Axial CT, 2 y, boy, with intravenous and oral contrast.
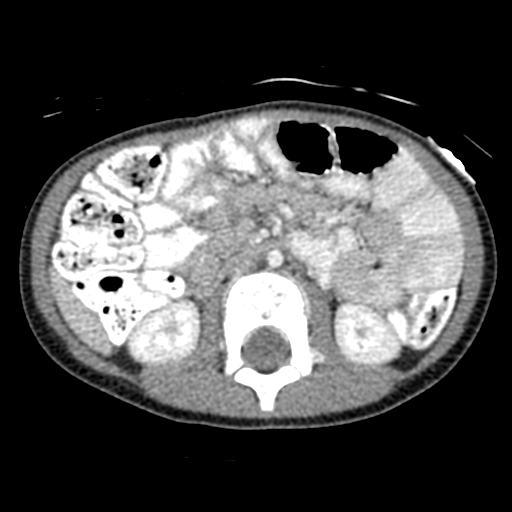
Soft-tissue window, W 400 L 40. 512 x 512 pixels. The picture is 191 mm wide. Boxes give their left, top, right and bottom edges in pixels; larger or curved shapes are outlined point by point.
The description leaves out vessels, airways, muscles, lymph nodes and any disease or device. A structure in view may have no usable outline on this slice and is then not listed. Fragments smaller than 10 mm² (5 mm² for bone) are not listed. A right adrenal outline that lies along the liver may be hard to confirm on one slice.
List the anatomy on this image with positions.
Liver: outline (49, 266) (65, 282) (75, 298) (84, 305) (100, 323) (111, 348) (109, 357) (98, 353) (82, 341) (65, 321) (52, 292) (48, 271). The duodenum is at outline (280, 238) (284, 238) (286, 240) (286, 248) (272, 249) (260, 255) (238, 261) (226, 271) (207, 296) (195, 296) (195, 290) (203, 276) (210, 267) (228, 251) (238, 246) (258, 244) (269, 239). Small intestine: outline (244, 116) (275, 118) (272, 143) (287, 168) (306, 181) (321, 180) (333, 174) (373, 179) (407, 150) (444, 192) (460, 220) (465, 242) (460, 281) (450, 285) (410, 288) (382, 312) (368, 303) (338, 300) (315, 283) (291, 253) (285, 235) (295, 210) (287, 202) (279, 203) (247, 241) (230, 247) (217, 257) (193, 284) (178, 271) (142, 268) (146, 256) (145, 231) (135, 207) (153, 202) (158, 195) (170, 159) (167, 147). Large intestine at outline (138, 145) (160, 145) (168, 157) (155, 196) (133, 206) (143, 230) (144, 254) (139, 269) (179, 274) (187, 289) (178, 298) (144, 315) (125, 342) (116, 345) (97, 316) (52, 263) (51, 253) (64, 204) (84, 175) (110, 154); outline (282, 118) (372, 128) (397, 140) (401, 150) (374, 176) (332, 172) (322, 177) (305, 178) (290, 168) (274, 141) (276, 125); outline (451, 286) (457, 288) (455, 303) (436, 339) (423, 350) (405, 347) (386, 316) (387, 309) (412, 290). The right kidney is at outline (181, 299) (193, 301) (198, 309) (199, 334) (194, 350) (185, 357) (160, 365) (144, 365) (133, 359) (126, 345) (135, 327) (151, 313). Left kidney: outline (345, 301) (373, 308) (391, 325) (400, 345) (400, 352) (395, 358) (379, 365) (362, 365) (351, 363) (343, 357) (334, 336) (334, 317) (338, 305). Skeleton at outline (262, 272) (276, 274) (292, 282) (299, 290) (304, 301) (307, 344) (314, 354) (309, 373) (283, 385) (277, 391) (270, 410) (263, 410) (256, 391) (236, 381) (234, 376) (245, 367) (268, 375) (289, 365) (292, 350) (284, 333) (273, 325) (260, 325) (251, 330) (240, 346) (242, 364) (231, 373) (226, 372) (228, 352) (224, 321) (229, 291) (235, 279). The outer skin contour is at outline (270, 100) (325, 102) (374, 114) (432, 139) (465, 167) (479, 192) (492, 228) (496, 278) (483, 323) (461, 359) (431, 387) (388, 411) (352, 423) (305, 429) (241, 430) (173, 421) (116, 399) (65, 371) (50, 358) (34, 336) (24, 312) (19, 285) (23, 228) (30, 208) (48, 178) (79, 151) (129, 128).